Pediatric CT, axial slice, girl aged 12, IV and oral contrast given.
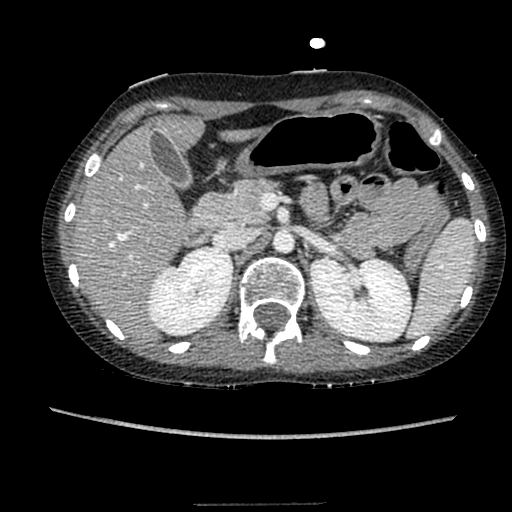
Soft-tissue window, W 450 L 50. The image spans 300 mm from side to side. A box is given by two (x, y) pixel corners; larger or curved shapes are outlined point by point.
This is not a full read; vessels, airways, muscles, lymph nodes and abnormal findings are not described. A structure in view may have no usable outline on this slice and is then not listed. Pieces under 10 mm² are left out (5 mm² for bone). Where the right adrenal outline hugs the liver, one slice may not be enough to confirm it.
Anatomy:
| Structure | Location |
|---|---|
| Liver | outline (182, 118) (203, 120) (205, 123) (202, 135) (186, 151) (182, 152) (171, 136) (158, 126) (152, 127) (145, 139) (152, 166) (181, 202) (184, 224) (177, 251) (157, 270) (148, 285) (143, 308) (158, 340) (144, 344) (129, 337) (86, 294) (73, 253) (74, 228) (84, 194) (116, 145) (144, 124); (218, 126)-(264, 141) |
| Gallbladder | outline (155, 128) (164, 132) (179, 151) (191, 176) (191, 181) (187, 186) (181, 187) (167, 180) (152, 162) (148, 150) (147, 139) (149, 133) |
| Right kidney | outline (203, 247) (216, 248) (229, 256) (232, 275) (228, 297) (217, 315) (196, 331) (187, 335) (166, 333) (153, 323) (148, 314) (150, 287) (162, 269) (178, 267) (188, 252) |
| Duodenum | (183, 221)-(211, 246) |
| Pancreas | outline (255, 178) (269, 180) (276, 185) (274, 192) (266, 192) (259, 200) (260, 207) (269, 216) (268, 220) (242, 226) (214, 227) (203, 223) (194, 216) (194, 205) (203, 194) (208, 192) (228, 193) (232, 190) (233, 182) |
| Stomach | outline (350, 110) (366, 112) (381, 127) (379, 146) (369, 160) (349, 167) (305, 168) (252, 177) (244, 176) (236, 169) (240, 153) (275, 122) (299, 114) (323, 116) |
| Spinal canal | (255, 303)-(286, 327) |
| Small intestine | (300, 181)-(329, 225); outline (370, 172) (385, 174) (392, 182) (411, 177) (421, 187) (439, 181) (447, 186) (448, 205) (407, 241) (386, 250) (376, 247) (371, 257) (360, 260) (342, 250) (333, 236) (352, 214) (365, 208) (353, 201) (345, 205) (334, 203) (329, 189) (331, 182) (341, 174) (350, 174) (359, 182) |
| Left kidney | outline (321, 257) (339, 262) (350, 270) (365, 261) (382, 260) (398, 271) (409, 289) (411, 310) (407, 324) (397, 338) (386, 343) (356, 339) (339, 332) (325, 320) (310, 276) (311, 263) |
| Large intestine | (385, 119)-(442, 174); outline (448, 211) (449, 215) (447, 219) (424, 250) (415, 272) (412, 273) (408, 270) (404, 263) (404, 255) (406, 249) (430, 222) |
| Spleen | outline (458, 217) (469, 220) (475, 233) (473, 264) (467, 283) (451, 308) (435, 326) (418, 337) (408, 339) (406, 334) (414, 312) (426, 255) (450, 221) |
| Bones | (64, 205)-(75, 220); (68, 265)-(78, 284); (86, 155)-(99, 175); (107, 321)-(123, 338); (170, 342)-(188, 353); outline (265, 258) (278, 258) (289, 263) (299, 272) (303, 280) (303, 297) (295, 312) (301, 338) (291, 337) (276, 343) (273, 346) (275, 360) (272, 363) (264, 359) (267, 346) (285, 328) (291, 317) (284, 305) (276, 301) (268, 301) (254, 308) (253, 318) (256, 325) (263, 331) (262, 337) (249, 334) (241, 339) (239, 331) (240, 282) (253, 263); (345, 341)-(368, 354); (413, 336)-(428, 349); (430, 131)-(440, 144); (461, 287)-(471, 305); (462, 174)-(473, 189); (474, 220)-(485, 240) |
| Skin surface | outline (317, 68) (369, 72) (404, 86) (453, 131) (489, 175) (503, 212) (507, 253) (499, 289) (481, 326) (450, 359) (420, 375) (352, 387) (322, 387) (296, 382) (265, 382) (222, 389) (185, 387) (139, 379) (107, 363) (68, 324) (52, 296) (44, 272) (42, 219) (52, 185) (64, 163) (104, 111) (124, 92) (180, 72) (279, 75) |